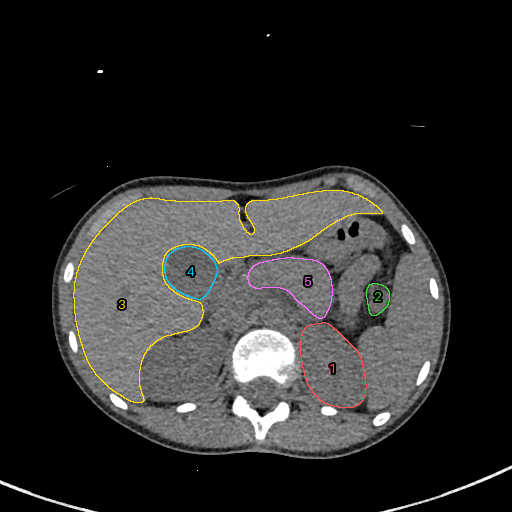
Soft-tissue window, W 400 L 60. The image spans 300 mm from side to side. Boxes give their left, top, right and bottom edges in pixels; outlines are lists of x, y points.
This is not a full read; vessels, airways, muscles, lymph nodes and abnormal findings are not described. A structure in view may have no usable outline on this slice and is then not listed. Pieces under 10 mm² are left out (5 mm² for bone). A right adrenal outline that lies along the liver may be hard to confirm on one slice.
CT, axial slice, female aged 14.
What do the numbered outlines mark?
1: left kidney
2: large intestine
3: liver
4: gallbladder
5: pancreas
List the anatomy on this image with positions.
Spinal canal: left=245, top=376, right=281, bottom=408
Liver: outline (322, 190) (358, 194) (376, 205) (382, 213) (348, 215) (308, 241) (271, 255) (233, 257) (218, 263) (198, 245) (183, 244) (170, 249) (162, 263) (163, 278) (178, 294) (201, 303) (203, 314) (199, 324) (190, 330) (162, 337) (146, 351) (139, 370) (142, 402) (124, 398) (95, 374) (78, 335) (74, 281) (86, 249) (119, 211) (136, 200) (150, 197) (176, 201) (234, 200) (239, 207) (239, 219) (251, 234) (254, 228) (245, 212) (249, 201)
Gallbladder: left=164, top=246, right=217, bottom=299
Spleen: outline (406, 252) (419, 265) (429, 291) (432, 316) (429, 342) (409, 387) (389, 405) (369, 411) (368, 378) (358, 340) (368, 328) (385, 324) (396, 267)
Stomach: outline (353, 216) (361, 216) (378, 223) (387, 233) (388, 238) (385, 244) (378, 248) (355, 250) (331, 262) (323, 261) (307, 251) (308, 245) (317, 236) (335, 224)
Pancreas: outline (286, 257) (316, 260) (327, 269) (331, 279) (332, 295) (324, 317) (318, 318) (313, 315) (285, 289) (279, 287) (255, 288) (249, 284) (247, 276) (253, 265)
Duodenum: outline (236, 259) (244, 262) (242, 269) (220, 293) (215, 308) (211, 311) (208, 310) (204, 306) (204, 301) (216, 283) (219, 275) (220, 266) (227, 261)
Small intestine: outline (367, 252) (374, 254) (381, 263) (363, 289) (358, 323) (352, 328) (343, 329) (330, 317) (331, 312) (338, 303) (338, 278) (351, 263)
Large intestine: left=366, top=283, right=389, bottom=315
Right kidney: outline (209, 326) (227, 342) (225, 355) (211, 384) (183, 400) (147, 399) (141, 384) (141, 370) (148, 351) (165, 338) (179, 338)
Left kidney: outline (321, 322) (328, 323) (336, 329) (361, 357) (366, 384) (365, 395) (363, 400) (353, 407) (338, 407) (324, 403) (306, 382) (300, 356) (301, 335) (306, 326)
Skeleton: left=64, top=264, right=73, bottom=281; left=69, top=332, right=77, bottom=351; left=110, top=394, right=127, bottom=409; left=177, top=403, right=195, bottom=412; outline (256, 330) (278, 332) (287, 338) (293, 348) (293, 361) (278, 370) (279, 375) (284, 374) (287, 376) (282, 383) (268, 375) (259, 375) (245, 382) (235, 377) (237, 374) (233, 367) (232, 356) (235, 347) (244, 336); outline (238, 396) (242, 397) (246, 401) (246, 403) (261, 418) (272, 412) (281, 402) (287, 404) (288, 415) (283, 420) (274, 422) (268, 428) (264, 437) (262, 439) (258, 439) (255, 435) (256, 433) (254, 426) (250, 420) (245, 416) (239, 416) (233, 411) (234, 402); left=321, top=406, right=336, bottom=415; left=373, top=412, right=389, bottom=425; left=402, top=225, right=414, bottom=243; left=417, top=362, right=429, bottom=384; left=430, top=278, right=438, bottom=298
Outer skin contour: outline (329, 165) (357, 168) (384, 184) (426, 234) (443, 267) (451, 306) (447, 349) (434, 386) (414, 413) (391, 434) (365, 449) (340, 457) (308, 459) (258, 452) (205, 455) (178, 451) (142, 437) (99, 409) (68, 371) (58, 349) (52, 319) (52, 281) (56, 262) (67, 237) (82, 216) (109, 191) (137, 178) (183, 176) (252, 182)